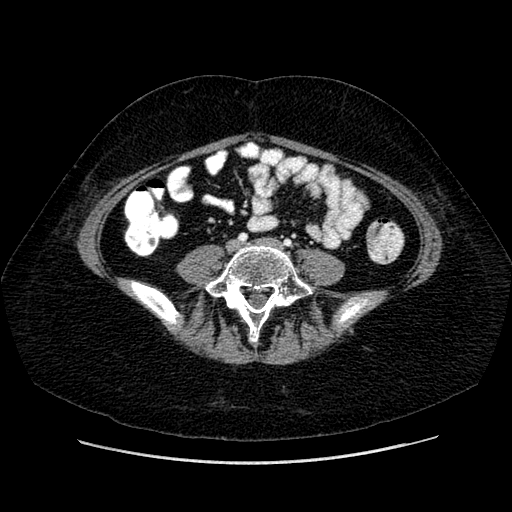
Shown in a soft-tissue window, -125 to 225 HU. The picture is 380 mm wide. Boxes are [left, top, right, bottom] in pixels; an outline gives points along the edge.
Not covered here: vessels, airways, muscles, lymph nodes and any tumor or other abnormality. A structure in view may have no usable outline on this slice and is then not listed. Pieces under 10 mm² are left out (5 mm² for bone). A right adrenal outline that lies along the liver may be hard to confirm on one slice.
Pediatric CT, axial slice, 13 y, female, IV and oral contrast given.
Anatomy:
Small intestine: [166, 165, 193, 202]; outline 204,194 208,194 222,199 233,200 235,202 235,208 233,213 230,214 212,205 205,205 201,199; [204, 149, 228, 175]; outline 246,141 263,148 279,147 287,157 304,155 308,163 316,161 320,166 331,162 338,177 350,178 361,187 371,205 351,237 342,239 335,249 319,245 306,232 305,224 307,220 319,227 322,224 326,212 325,198 311,199 304,187 292,181 286,182 271,196 278,226 263,232 249,230 247,223 252,216 254,188 246,172 259,161 245,159 236,152 236,146; 47.5 cm². Large intestine at outline 146,178 160,179 163,182 164,199 177,211 180,222 171,237 160,238 152,253 141,255 131,250 125,242 124,237 129,221 124,213 124,205 130,192; [367, 217, 404, 263]; 24.4 cm². Bones at outline 133,282 153,288 162,294 171,303 177,312 175,322 167,320 145,303 135,293 132,288; outline 252,246 269,247 284,254 293,266 297,278 311,289 309,294 299,296 287,305 274,304 259,327 255,341 250,338 250,327 240,311 236,307 229,307 223,295 212,295 206,289 208,284 223,274 236,254 with a hole 241,285 254,289 271,286 274,290 264,306 257,310 245,300 241,293; [340, 304, 360, 321]. The skin surface is at outline 211,74 248,80 318,76 345,82 395,108 430,143 511,258 510,292 499,332 481,375 469,390 415,415 354,433 295,441 239,443 214,438 182,439 127,427 81,409 37,385 12,332 1,292 2,271 64,176 113,117 156,88 177,80.